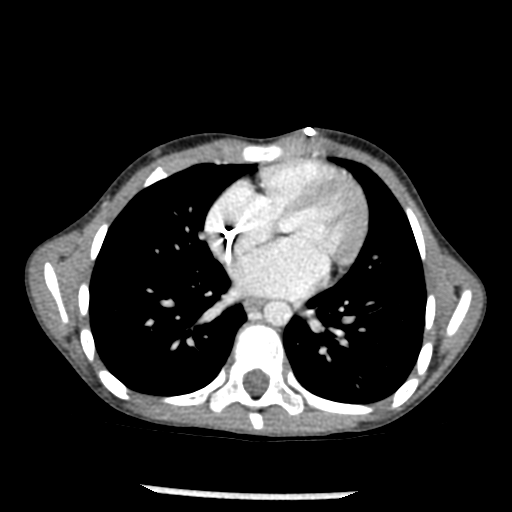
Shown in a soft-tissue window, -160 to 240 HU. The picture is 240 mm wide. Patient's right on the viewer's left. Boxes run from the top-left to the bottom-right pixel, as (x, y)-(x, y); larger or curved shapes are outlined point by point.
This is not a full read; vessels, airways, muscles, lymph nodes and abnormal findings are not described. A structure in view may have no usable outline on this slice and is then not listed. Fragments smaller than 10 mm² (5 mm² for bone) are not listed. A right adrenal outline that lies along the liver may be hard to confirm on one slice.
Axial CT image, 7 y, female, with intravenous and oral contrast.
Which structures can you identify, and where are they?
Right lung: outline (197, 164) (252, 166) (213, 200) (197, 234) (223, 268) (229, 286) (195, 324) (210, 322) (235, 305) (242, 307) (245, 320) (235, 333) (227, 358) (207, 384) (177, 395) (144, 393) (123, 383) (108, 369) (98, 353) (90, 325) (90, 280) (106, 234) (126, 205) (145, 188)
Heart: outline (295, 158) (330, 163) (354, 179) (367, 205) (366, 232) (354, 258) (322, 291) (301, 300) (256, 295) (241, 289) (230, 276) (206, 239) (204, 223) (212, 207) (236, 182) (257, 182) (261, 168)
Spinal canal: (243, 368)-(269, 396)
Esophagus: (246, 298)-(262, 310)
Left lung: outline (348, 162) (367, 167) (396, 199) (411, 228) (425, 284) (423, 332) (415, 363) (392, 393) (367, 403) (336, 401) (307, 389) (296, 377) (283, 341) (286, 326) (297, 316) (312, 332) (320, 334) (327, 330) (340, 345) (348, 345) (345, 332) (338, 327) (326, 326) (308, 305) (311, 298) (332, 287) (348, 272) (368, 233) (368, 201) (362, 186) (346, 167)
Skeleton: outline (46, 263) (48, 263) (52, 267) (57, 280) (61, 302) (67, 316) (67, 321) (65, 322) (62, 320) (56, 300) (45, 281) (44, 267); (78, 285)-(88, 314); (80, 329)-(94, 359); (91, 224)-(107, 258); (99, 371)-(127, 398); (145, 167)-(166, 185); outline (222, 370) (225, 374) (223, 382) (210, 391) (205, 397) (205, 399) (200, 403) (191, 405) (176, 405) (165, 401) (167, 398) (191, 394) (204, 388) (210, 384); outline (258, 323) (271, 328) (279, 339) (282, 348) (283, 382) (295, 395) (300, 396) (302, 401) (303, 408) (296, 414) (289, 413) (277, 403) (251, 406) (233, 401) (218, 412) (210, 406) (214, 395) (230, 378) (230, 371) (236, 361) (236, 347) (240, 334) (246, 328) with a hole (257, 367) (269, 375) (270, 384) (261, 398) (253, 401) (243, 388) (242, 376) (248, 370); (243, 146)-(281, 161); (249, 413)-(262, 429); outline (290, 372) (296, 382) (303, 389) (314, 396) (342, 404) (360, 405) (370, 408) (371, 410) (363, 414) (341, 414) (329, 412) (311, 405) (304, 395) (288, 382) (287, 376); (393, 379)-(417, 407); (407, 208)-(425, 258); (417, 343)-(431, 374); (426, 296)-(435, 328); outline (467, 290) (470, 292) (471, 296) (468, 308) (457, 329) (450, 335) (447, 332) (448, 325) (463, 293)
Outer skin contour: outline (303, 128) (336, 130) (361, 138) (384, 151) (406, 174) (434, 224) (474, 271) (484, 290) (483, 318) (463, 355) (425, 398) (397, 419) (374, 429) (320, 439) (281, 440) (159, 425) (137, 419) (111, 406) (82, 379) (39, 324) (25, 285) (26, 265) (31, 254) (45, 240) (86, 212) (130, 164) (164, 143) (202, 133) (267, 137)